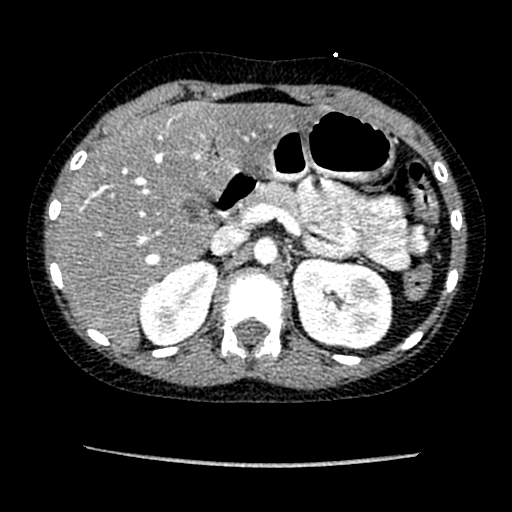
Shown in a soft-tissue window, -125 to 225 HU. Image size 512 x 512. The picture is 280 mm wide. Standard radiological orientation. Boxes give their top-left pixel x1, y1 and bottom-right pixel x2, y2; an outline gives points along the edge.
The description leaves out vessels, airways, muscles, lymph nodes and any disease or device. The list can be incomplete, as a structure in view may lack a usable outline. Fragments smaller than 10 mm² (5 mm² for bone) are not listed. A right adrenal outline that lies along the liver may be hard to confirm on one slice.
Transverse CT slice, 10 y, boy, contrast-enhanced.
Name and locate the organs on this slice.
Vertebral canal: x1=236 y1=322 x2=265 y2=343. Liver at outline [191, 101, 303, 104, 325, 109, 302, 129, 293, 126, 282, 130, 233, 169, 207, 197, 185, 196, 179, 200, 176, 216, 182, 225, 195, 227, 214, 215, 218, 220, 217, 228, 199, 257, 170, 269, 141, 291, 136, 304, 139, 339, 133, 349, 127, 349, 83, 323, 74, 313, 52, 249, 52, 235, 66, 186, 95, 148, 142, 116]. The gallbladder is at x1=178 y1=199 x2=207 y2=225. Stomach: outline [329, 110, 347, 112, 384, 130, 394, 145, 391, 171, 372, 183, 344, 181, 315, 169, 291, 182, 274, 179, 268, 171, 267, 161, 277, 139, 289, 130, 298, 130, 304, 135, 311, 123]. Pancreas at outline [268, 182, 285, 184, 292, 188, 299, 210, 298, 215, 292, 214, 283, 206, 273, 202, 263, 202, 253, 205, 246, 205, 247, 201, 264, 184]. Duodenum at outline [244, 168, 254, 171, 259, 176, 260, 183, 258, 187, 229, 213, 225, 215, 217, 213, 214, 210, 213, 205, 218, 191, 225, 181, 235, 171]. The small bowel is at outline [310, 175, 327, 178, 365, 197, 384, 193, 400, 197, 407, 205, 407, 221, 423, 227, 428, 241, 426, 250, 412, 256, 408, 267, 401, 272, 391, 271, 363, 255, 333, 259, 310, 251, 301, 237, 301, 210, 296, 191]. The large bowel is at x1=402 y1=258 x2=432 y2=300; outline [406, 158, 414, 158, 424, 165, 435, 192, 439, 205, 439, 224, 437, 236, 433, 239, 428, 237, 427, 228, 416, 214, 404, 166, 404, 160]. Right kidney: outline [194, 261, 205, 261, 217, 268, 215, 286, 203, 323, 194, 333, 174, 344, 158, 345, 151, 342, 144, 332, 139, 315, 143, 293, 151, 284, 171, 271]. Left kidney at outline [309, 259, 356, 264, 373, 270, 381, 277, 391, 296, 391, 317, 385, 333, 377, 342, 367, 347, 352, 348, 329, 345, 307, 334, 296, 304, 293, 277, 297, 266]. The bone is at x1=49 y1=200 x2=60 y2=219; x1=50 y1=263 x2=62 y2=287; x1=70 y1=151 x2=86 y2=169; x1=88 y1=329 x2=108 y2=345; x1=153 y1=347 x2=176 y2=357; outline [256, 274, 263, 274, 281, 289, 282, 305, 278, 316, 281, 319, 278, 334, 279, 352, 275, 356, 271, 353, 256, 355, 271, 329, 251, 315, 230, 327, 237, 341, 236, 345, 245, 356, 242, 357, 229, 350, 224, 355, 222, 341, 226, 320, 222, 315, 225, 310, 222, 305, 228, 301, 228, 286, 236, 276]; x1=334 y1=355 x2=359 y2=365; x1=402 y1=332 x2=421 y2=348; x1=434 y1=162 x2=447 y2=182; x1=446 y1=270 x2=457 y2=291; x1=451 y1=210 x2=462 y2=229. Body surface (skin) at outline [192, 51, 262, 60, 336, 56, 363, 62, 383, 70, 405, 85, 442, 129, 463, 160, 479, 193, 485, 219, 485, 253, 477, 293, 467, 318, 445, 353, 421, 376, 392, 391, 353, 399, 301, 403, 200, 403, 139, 395, 111, 387, 82, 370, 59, 346, 36, 301, 26, 259, 28, 212, 38, 179, 65, 136, 121, 79, 156, 58].